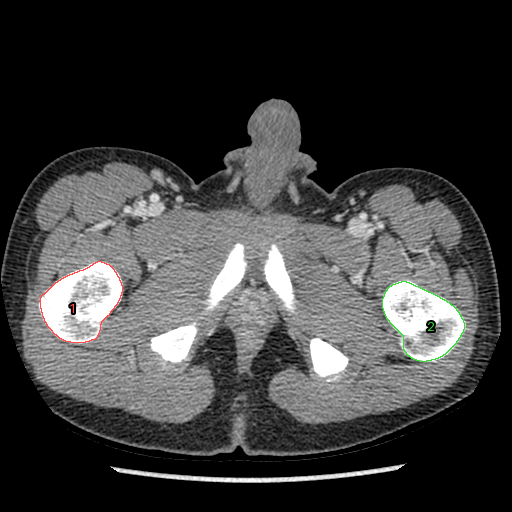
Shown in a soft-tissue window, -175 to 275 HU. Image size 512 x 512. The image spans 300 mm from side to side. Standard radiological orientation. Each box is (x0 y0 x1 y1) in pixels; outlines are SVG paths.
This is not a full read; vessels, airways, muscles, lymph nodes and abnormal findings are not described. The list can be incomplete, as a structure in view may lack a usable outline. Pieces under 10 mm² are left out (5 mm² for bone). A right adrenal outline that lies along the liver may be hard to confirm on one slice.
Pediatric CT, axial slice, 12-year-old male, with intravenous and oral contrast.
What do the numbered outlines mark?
1: upper right femur
2: upper left femur
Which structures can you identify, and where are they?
- Upper right femur: outline M97 261L109 264L116 272L122 285L120 298L101 322L95 339L85 342L65 341L54 334L44 321L40 297L61 278Z; area 16.0 cm²
- Upper left femur: outline M401 281L409 282L446 300L456 308L463 319V332L442 356L419 361L404 351L403 336L389 322L382 308V298L387 288Z; area 15.3 cm²
- Remaining bones: (150 323 196 362); outline M236 244H241L243 246V259L246 264L243 276L240 281L224 295L223 298L216 305L212 308L207 309L209 305L208 300L210 298V288L217 275L223 268L230 252Z; outline M272 245H275L281 254L285 270L290 279L293 295L292 310L285 306V303L266 280L264 267L268 259L269 250L272 248Z; (310 338 348 377)
- Body surface (skin): outline M270 100L283 101L294 110L299 121L301 143L313 163L315 178L322 186L332 188L369 170L407 167L442 177L470 203L485 230L493 255L500 310L497 339L478 381L463 399L423 421L368 443L316 455H174L114 443L70 424L50 407L34 383L16 344L1 298V251L26 189L55 159L74 150L96 146L149 152L169 160L194 178H204L216 171L225 158L246 140L251 116L260 105Z